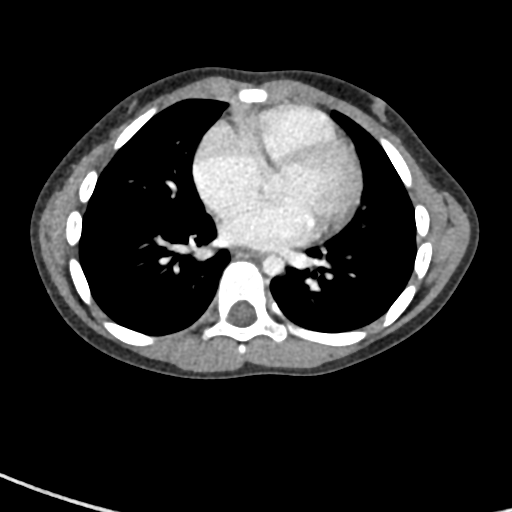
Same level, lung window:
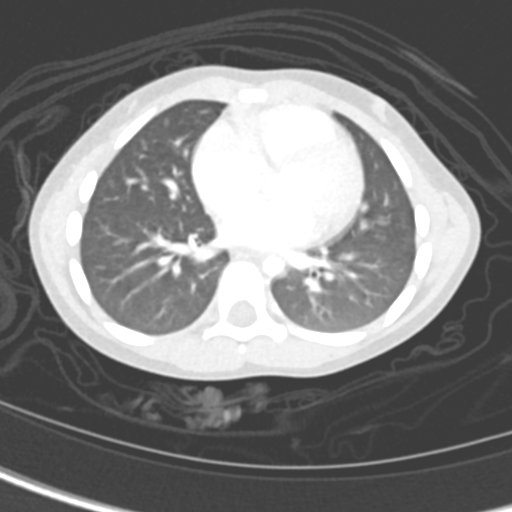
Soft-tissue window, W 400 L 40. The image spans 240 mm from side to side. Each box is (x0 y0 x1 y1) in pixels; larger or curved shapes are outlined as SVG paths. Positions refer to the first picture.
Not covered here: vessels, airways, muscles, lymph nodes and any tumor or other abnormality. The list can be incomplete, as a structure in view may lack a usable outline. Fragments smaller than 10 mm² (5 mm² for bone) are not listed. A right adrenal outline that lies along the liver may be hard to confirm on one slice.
CT, axial slice, 5-year-old girl, contrast given.
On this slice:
Right lung: outline M184 100H214L226 104L202 133L191 156V181L204 212L213 223L215 236L199 244L196 240L198 235L190 233L182 243L165 239L158 232L135 250L138 252L149 246L163 250L164 253L155 260L161 267L157 273L159 276L169 268L175 276L180 273V260H173L175 256H188L199 263L225 250L229 260L217 278L211 300L196 319L175 331L152 335L119 323L94 298L80 261L82 223L98 179L121 148L155 116Z with a hole M166 178L173 179L178 185V195L174 200L163 182Z; 47.9 cm²
Right nipple region: (126 96 138 113)
Heart: outline M281 105L319 110L345 133L359 164V199L346 222L322 241L289 250L239 247L226 240L216 228L214 217L194 178V158L206 132L216 122L252 110Z; 43.1 cm²
Spinal canal: (227 301 256 326)
Esophagus: (230 248 260 257)
Left lung: outline M335 113L342 114L363 129L380 146L399 177L413 209L415 256L403 288L380 315L351 329L321 331L293 321L280 308L271 285L273 280L283 278L291 270L305 273L302 281L315 308L316 300L312 294L323 291L319 280L331 282L339 266L328 258V245L358 213L368 207L362 200L364 171L356 144L333 117Z; 29.0 cm²
Left nipple region: (371 97 387 122)
Bones: (66 212 81 244); outline M71 260H75L78 263L87 283L89 289L88 303L81 297L74 284L70 272Z; (79 172 96 201); outline M107 322L116 324L147 336L152 339V342L146 345H134L126 343L117 338L106 328L104 325Z; outline M151 109L155 110L152 115L123 144L117 148L115 147V143L121 133L133 121Z; outline M234 262L248 263L257 269L263 281L265 311L273 322L285 328L286 335L282 340L276 341L266 334H258L247 340H238L223 334L205 336V332L221 319L219 312L220 284L224 272Z with a hole M238 299L249 301L254 306L258 318L253 324L244 328L233 326L225 321L230 306Z; (239 89 266 102); outline M289 326L293 329H302L311 332L328 334H337L345 332H363L365 334L361 339L351 344L334 346L306 339L292 332Z; outline M383 139L389 142L398 151L405 162L411 177V183L409 185H407L403 181L388 156L381 142Z; outline M409 286H413L415 289L409 303L391 323L388 325H384L386 315L391 306L403 291Z; (415 205 429 235); (415 243 432 277)
Skin surface: outline M203 67L303 70L326 74L376 96L410 126L462 188L478 224L475 252L465 273L444 305L428 322L395 345L327 373L218 379L173 376L126 363L96 348L70 327L52 302L32 252L31 218L44 184L79 139L119 102L157 80Z